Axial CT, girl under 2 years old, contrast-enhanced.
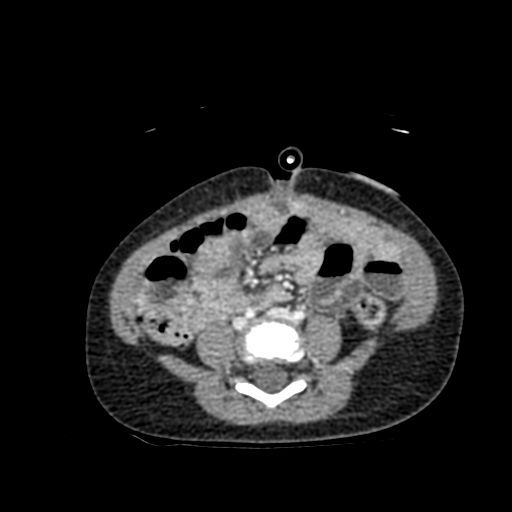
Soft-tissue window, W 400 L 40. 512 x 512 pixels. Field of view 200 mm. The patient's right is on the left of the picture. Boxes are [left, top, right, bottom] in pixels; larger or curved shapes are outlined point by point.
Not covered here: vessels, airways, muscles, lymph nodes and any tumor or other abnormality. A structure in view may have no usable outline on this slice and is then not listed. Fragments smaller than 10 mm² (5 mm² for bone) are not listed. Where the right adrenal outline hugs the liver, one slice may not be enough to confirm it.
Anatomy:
The small intestine is at outline 273,198 302,200 380,226 396,242 401,256 370,253 358,271 361,293 342,311 322,312 312,309 307,292 292,272 279,270 266,276 258,275 257,269 270,252 266,248 256,249 239,271 242,290 251,295 277,282 293,298 265,308 243,309 198,331 199,302 190,288 192,261 209,242 226,234 227,215. Large intestine: outline 219,216 224,218 223,234 207,241 189,259 187,289 196,302 193,339 183,347 156,343 142,330 136,316 136,301 144,269 160,250 184,230; [312, 241, 354, 301]; outline 378,257 395,260 403,266 405,271 405,288 400,295 386,301 386,314 382,324 377,329 370,330 363,327 355,319 352,309 356,300 367,293 361,278 362,267 367,260. Bones: outline 298,380 303,380 306,384 305,387 302,390 282,400 273,407 269,407 262,401 248,394 238,391 235,387 238,382 244,382 253,385 267,394 276,394 291,383; [246, 322, 303, 361]. Skin surface at outline 299,164 352,172 396,193 444,246 458,271 465,302 459,351 447,384 428,406 397,425 313,447 247,449 214,444 189,446 164,438 133,434 102,408 86,372 86,305 101,265 140,221 197,182 244,165 259,166 276,176 283,176.